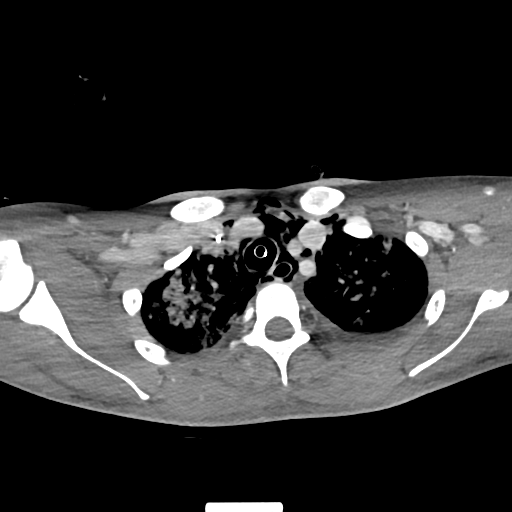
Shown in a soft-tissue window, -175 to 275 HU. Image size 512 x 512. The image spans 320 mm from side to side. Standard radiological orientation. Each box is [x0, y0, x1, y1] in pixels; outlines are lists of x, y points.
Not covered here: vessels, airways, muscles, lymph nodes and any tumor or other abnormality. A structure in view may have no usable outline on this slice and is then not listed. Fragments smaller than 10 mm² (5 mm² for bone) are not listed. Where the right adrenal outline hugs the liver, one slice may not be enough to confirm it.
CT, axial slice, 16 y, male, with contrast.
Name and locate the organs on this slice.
Spinal canal at [266, 317, 290, 340]. Right lung at outline 265,197 270,199 270,203 265,205 264,212 271,217 271,264 265,272 267,280 257,281 255,292 243,310 229,317 226,329 221,329 217,337 206,330 196,350 179,352 167,347 148,330 142,318 146,289 152,283 165,282 161,301 173,326 181,325 189,330 198,321 206,326 216,307 204,301 196,288 193,274 188,279 188,286 183,283 181,265 193,253 198,259 206,255 237,259 243,241 248,241 247,247 265,235 266,226 256,210 259,200 with a hole 209,278 219,284 216,290 210,286. The left lung is at outline 335,225 355,238 380,234 386,247 396,238 423,262 427,272 427,297 409,321 383,332 346,331 322,314 306,297 304,283 316,274 315,255. The esophagus is at [272, 262, 291, 278]. Bones at [0, 239, 33, 311]; outline 40,281 44,282 76,345 95,360 129,378 148,396 146,399 142,399 125,380 72,349 49,328 38,324 30,324 20,318 20,310 30,300; [123, 288, 141, 315]; [135, 339, 168, 364]; outline 188,246 191,246 191,252 182,262 172,269 164,268 164,263 167,260 177,255; [171, 196, 223, 223]; outline 275,282 288,286 294,293 299,309 298,315 301,329 309,336 309,339 298,346 287,359 286,384 281,379 281,372 277,362 261,347 249,345 243,340 244,336 253,330 256,322 256,298 258,293 with a hole 276,315 286,318 293,326 295,332 289,339 275,342 265,336 264,328 267,321; [244, 308, 253, 320]; [300, 186, 343, 215]; [344, 223, 371, 237]; [405, 231, 428, 255]; outline 487,289 492,289 497,292 507,290 508,296 501,305 483,311 473,321 464,336 446,354 411,376 409,373 416,366 443,351 462,334 472,318 480,296; [425, 289, 445, 325]. Skin surface: outline 452,175 510,176 511,179 509,365 380,411 219,427 187,427 97,412 1,383 2,205 64,202 99,208 126,208 189,190 273,190 329,178 390,180.